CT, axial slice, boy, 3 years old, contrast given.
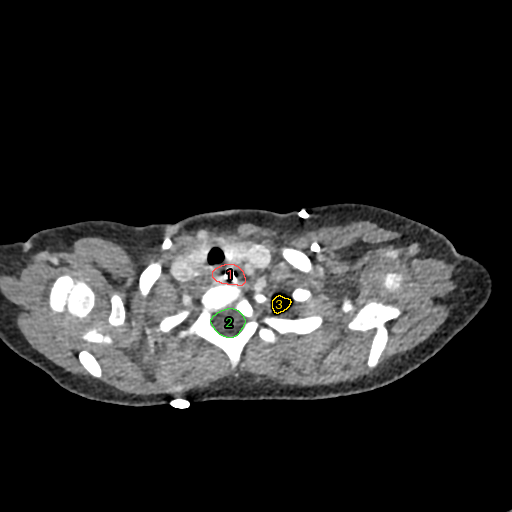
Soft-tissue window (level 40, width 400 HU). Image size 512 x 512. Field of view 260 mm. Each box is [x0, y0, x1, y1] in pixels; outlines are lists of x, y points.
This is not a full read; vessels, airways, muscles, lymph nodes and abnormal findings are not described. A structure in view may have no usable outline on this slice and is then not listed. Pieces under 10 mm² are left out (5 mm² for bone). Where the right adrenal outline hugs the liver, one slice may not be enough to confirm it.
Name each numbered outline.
1: esophagus
2: spinal canal
3: left lung
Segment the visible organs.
Spinal canal: [210, 308, 245, 337]
Esophagus: [212, 264, 245, 285]
Left lung: [272, 295, 291, 313]
Bones: [50, 276, 94, 317]; [79, 351, 101, 376]; [84, 330, 110, 342]; [109, 295, 124, 325]; [139, 264, 160, 294]; [160, 311, 188, 331]; outline 218,285 236,286 239,292 229,303 217,309 212,308 209,310 209,324 212,328 221,336 235,337 243,330 247,323 253,321 257,324 254,332 243,345 239,358 234,364 219,346 195,332 190,332 191,327 205,308 202,301 203,296 210,288; [236, 300, 252, 316]; [257, 296, 267, 303]; [260, 329, 274, 341]; [265, 316, 321, 333]; [286, 250, 310, 271]; [293, 288, 310, 301]; [343, 301, 352, 311]; outline 372,302 381,304 383,306 395,308 398,310 399,313 397,316 388,319 383,323 382,325 387,332 387,340 376,363 370,366 368,364 368,359 372,343 378,331 378,328 373,327 366,330 352,329 349,327 349,324 365,306; [386, 274, 397, 287]
Skin surface: outline 342,203 382,208 428,226 478,262 489,276 489,295 477,314 433,356 391,383 361,393 325,399 213,400 185,406 121,405 69,391 1,343 1,243 84,221 145,225 219,210 290,211